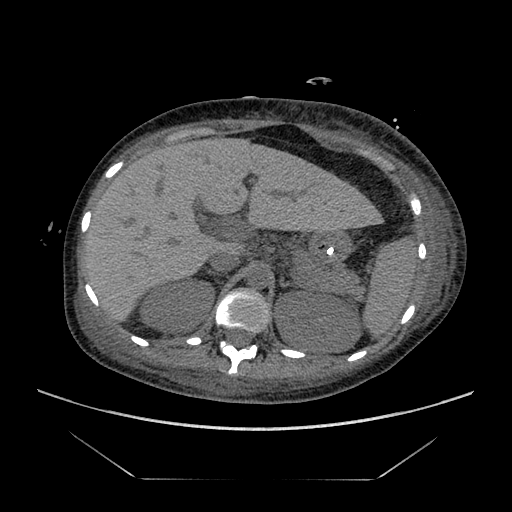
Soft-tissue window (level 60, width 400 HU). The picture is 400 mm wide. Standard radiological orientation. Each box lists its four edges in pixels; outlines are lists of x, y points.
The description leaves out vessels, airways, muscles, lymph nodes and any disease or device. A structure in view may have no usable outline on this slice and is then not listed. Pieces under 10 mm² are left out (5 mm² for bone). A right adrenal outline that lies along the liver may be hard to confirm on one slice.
Transverse CT slice, female aged 15.
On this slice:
- Liver: outline (218, 138) (246, 140) (318, 166) (362, 194) (383, 221) (335, 230) (253, 226) (248, 222) (247, 213) (250, 194) (258, 177) (249, 172) (242, 179) (247, 195) (236, 211) (214, 213) (197, 194) (192, 203) (195, 223) (202, 235) (221, 242) (241, 244) (243, 253) (216, 251) (193, 274) (150, 287) (122, 320) (108, 316) (88, 277) (85, 257) (92, 218) (104, 192) (131, 163) (147, 154) (178, 144); about 160.5 cm² on this slice
- Right kidney: outline (187, 279) (206, 280) (214, 290) (211, 308) (195, 327) (185, 333) (167, 334) (142, 321) (139, 313) (140, 306) (154, 289); about 19.4 cm² on this slice
- Gallbladder: left=193, top=198, right=204, bottom=211
- Spinal canal: left=225, top=327, right=251, bottom=346
- Left kidney: outline (296, 291) (328, 294) (350, 303) (357, 314) (360, 326) (360, 336) (354, 345) (336, 353) (314, 353) (285, 342) (276, 325) (274, 303) (281, 295); about 27.2 cm² on this slice
- Left adrenal gland: left=279, top=276, right=297, bottom=288
- Pancreas: outline (286, 243) (298, 245) (324, 264) (334, 265) (343, 263) (348, 266) (359, 277) (364, 286) (365, 294) (363, 300) (360, 302) (345, 295) (315, 291) (299, 286) (293, 277) (292, 253) (284, 245); about 14.3 cm² on this slice
- Stomach: left=308, top=231, right=352, bottom=263; about 7.2 cm² on this slice
- Spleen: outline (410, 238) (416, 243) (416, 263) (411, 286) (393, 323) (381, 334) (372, 335) (366, 325) (364, 309) (371, 287) (376, 256) (383, 246); about 21.0 cm² on this slice
- Skeleton: left=82, top=213, right=89, bottom=230; left=86, top=286, right=97, bottom=303; left=106, top=163, right=121, bottom=177; left=132, top=336, right=147, bottom=345; left=188, top=337, right=200, bottom=345; outline (233, 294) (238, 295) (231, 301) (227, 307) (228, 320) (232, 324) (226, 325) (223, 323) (219, 323) (216, 320) (216, 311) (218, 306) (227, 296); outline (222, 342) (234, 347) (237, 350) (249, 349) (252, 346) (255, 346) (256, 351) (252, 357) (241, 360) (237, 365) (236, 371) (234, 373) (231, 373) (229, 370) (232, 363) (230, 358) (222, 350) (220, 345); left=283, top=350, right=302, bottom=357; left=349, top=352, right=364, bottom=360; left=402, top=306, right=413, bottom=322; left=412, top=199, right=419, bottom=213; left=418, top=245, right=425, bottom=257
- Outer skin contour: outline (246, 96) (338, 104) (394, 125) (422, 152) (439, 175) (455, 203) (465, 234) (463, 279) (453, 304) (440, 323) (384, 372) (351, 389) (313, 401) (279, 405) (226, 403) (164, 391) (97, 362) (79, 346) (66, 320) (64, 234) (82, 188) (105, 154) (129, 132) (169, 110) (195, 102)